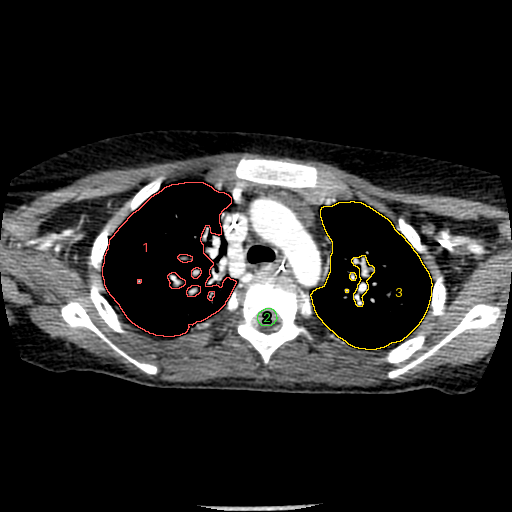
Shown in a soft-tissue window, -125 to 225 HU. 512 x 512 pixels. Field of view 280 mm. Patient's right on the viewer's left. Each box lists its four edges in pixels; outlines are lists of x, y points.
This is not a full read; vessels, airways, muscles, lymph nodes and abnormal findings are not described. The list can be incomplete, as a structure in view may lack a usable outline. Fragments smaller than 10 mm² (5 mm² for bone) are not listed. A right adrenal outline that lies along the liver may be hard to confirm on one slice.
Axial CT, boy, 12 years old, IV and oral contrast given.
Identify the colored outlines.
1: right lung
2: vertebral canal
3: left lung
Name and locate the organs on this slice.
- Right lung: outline (184, 182) (203, 182) (231, 197) (231, 203) (219, 215) (221, 234) (211, 233) (206, 225) (200, 240) (203, 252) (213, 262) (205, 285) (220, 287) (226, 277) (236, 283) (218, 311) (189, 324) (185, 333) (155, 335) (132, 323) (107, 291) (102, 276) (104, 255) (109, 239) (133, 212) (164, 187) with a hole (180, 254) (189, 255) (192, 259) (183, 262) (177, 257) with a hole (172, 272) (185, 281) (182, 286) (172, 288) (169, 285) (167, 276) with a hole (192, 285) (199, 286) (200, 291) (188, 296) (186, 291)
- Vertebral canal: left=257, top=308, right=277, bottom=325
- Esophagus: left=277, top=263, right=285, bottom=272
- Left lung: outline (350, 201) (361, 202) (387, 218) (417, 253) (432, 283) (429, 304) (419, 324) (402, 340) (376, 349) (354, 347) (338, 337) (317, 316) (310, 296) (313, 290) (324, 285) (330, 271) (332, 242) (322, 224) (320, 209) with a hole (362, 255) (374, 271) (366, 280) (368, 288) (361, 297) (362, 305) (358, 306) (353, 294) (361, 279) (359, 268) (351, 260)
- Bone: outline (70, 303) (77, 303) (85, 310) (90, 321) (107, 341) (88, 327) (79, 325) (71, 326) (64, 319) (61, 314) (62, 309); outline (105, 231) (107, 232) (107, 245) (101, 259) (97, 262) (96, 267) (91, 262) (92, 249) (97, 238); outline (94, 286) (98, 289) (98, 294) (107, 302) (113, 310) (119, 328) (121, 330) (120, 331) (111, 328) (99, 314) (95, 304) (91, 299) (91, 292); outline (110, 344) (138, 363) (155, 367) (156, 371) (154, 373) (149, 373) (145, 371) (113, 348); left=130, top=181, right=159, bottom=209; left=229, top=293, right=237, bottom=308; outline (243, 159) (271, 160) (275, 162) (285, 162) (312, 167) (316, 172) (316, 183) (314, 186) (292, 187) (260, 183) (244, 179) (238, 177) (236, 174) (236, 169); outline (266, 283) (272, 286) (272, 290) (280, 289) (284, 292) (295, 294) (297, 308) (292, 323) (298, 329) (297, 334) (292, 339) (286, 340) (279, 345) (270, 354) (267, 361) (264, 360) (261, 353) (252, 343) (238, 332) (238, 327) (241, 325) (248, 325) (265, 335) (277, 333) (281, 329) (283, 320) (271, 307) (265, 307) (260, 310) (248, 322) (243, 313) (246, 293) (255, 284) (263, 285); left=301, top=294, right=309, bottom=313; outline (420, 336) (423, 338) (421, 347) (415, 350) (407, 358) (397, 363) (394, 363) (388, 359) (390, 354) (403, 343); outline (480, 304) (498, 309) (497, 317) (493, 323) (490, 323) (486, 327) (474, 327) (465, 329) (456, 334) (430, 355) (404, 372) (394, 377) (389, 376) (390, 372) (401, 369) (414, 362) (439, 344) (459, 325) (465, 317) (465, 315) (472, 308); left=399, top=220, right=423, bottom=250; outline (439, 278) (441, 279) (440, 283) (445, 290) (445, 297) (443, 307) (441, 310) (442, 313) (435, 314) (433, 312) (434, 308) (432, 305) (432, 298) (434, 286)
- Body surface (skin): outline (164, 129) (294, 136) (428, 156) (478, 168) (493, 175) (510, 211) (510, 301) (491, 355) (477, 382) (469, 390) (455, 394) (434, 390) (392, 394) (306, 394) (176, 389) (141, 385) (86, 371) (51, 371) (25, 359) (16, 344) (1, 300) (1, 211) (12, 183) (35, 164) (81, 144) (120, 134)